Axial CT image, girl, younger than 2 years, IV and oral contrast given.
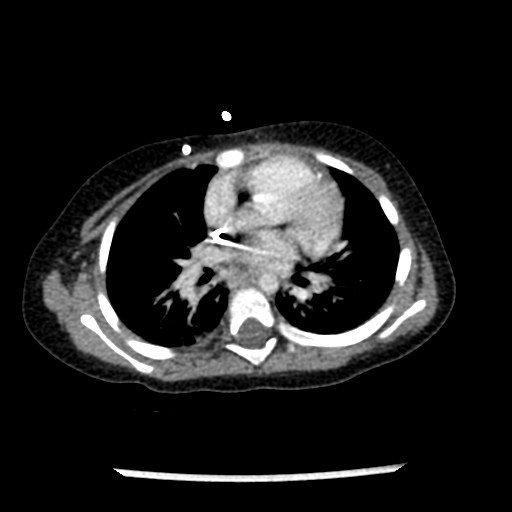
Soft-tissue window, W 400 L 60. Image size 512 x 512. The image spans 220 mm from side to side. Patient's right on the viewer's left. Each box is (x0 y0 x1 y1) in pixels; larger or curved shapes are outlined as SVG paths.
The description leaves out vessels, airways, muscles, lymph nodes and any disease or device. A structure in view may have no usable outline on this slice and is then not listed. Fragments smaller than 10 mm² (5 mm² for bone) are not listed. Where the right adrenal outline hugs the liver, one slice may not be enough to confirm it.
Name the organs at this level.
Right lung, heart, esophagus, vertebral canal and left lung.
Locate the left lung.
Outline M335 171L351 176L369 191L392 227L398 245L393 281L384 299L366 318L338 331L295 323L281 309L282 304L288 302L292 311L304 320L315 308V296L336 285L331 273L334 265L350 251L349 240L344 236L346 196L334 177Z.
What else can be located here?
Right lung: outline M201 165L215 169L203 197L205 235L188 246L186 257L176 261L181 270L169 287L185 304V330L170 345L155 343L132 330L112 304L107 288L112 240L122 219L147 190L172 172L193 170Z; outline M215 290H222L225 293V307L215 325L203 328L197 321V314L200 303L207 295Z
Heart: outline M280 152L296 156L336 185L343 200L342 217L332 243L318 258L294 267L263 269L234 260L209 243L204 216L205 195L208 184L217 174Z
Esophagus: (236 271 252 283)
Vertebral canal: outline M249 320H255L260 323L266 332L265 341L261 345L254 348L244 345L238 339V332L240 328L245 322Z
Bone: outline M84 314H89L95 320L103 334L115 346L138 362L151 366V371L146 372L139 370L126 358L113 350L94 331L81 322L80 319Z; (98 294 119 331); (99 222 114 271); (128 340 172 359); (217 150 243 169); (227 338 275 363); outline M249 289L255 290L266 300L273 321L271 325L267 326L257 318L249 316L241 323L235 334H233L230 330L232 319V302L239 292Z; outline M389 307H392L391 312L375 331L358 342L344 346L303 345L286 336L280 327L281 325H284L286 327L294 328L302 332L318 335L342 334L358 328Z; (316 153 348 171); (380 196 397 223); outline M419 300L425 301V305L420 310L404 319L386 336H380L405 311Z; (396 248 411 284)
Body surface (skin): outline M308 121L340 124L376 140L397 159L417 189L433 221L453 283L447 312L423 342L326 383L293 387L265 384L242 389L199 387L187 392H162L138 382L118 383L83 373L55 357L33 337L22 314V294L30 257L76 191L96 171L119 156L153 142L193 135L232 134Z